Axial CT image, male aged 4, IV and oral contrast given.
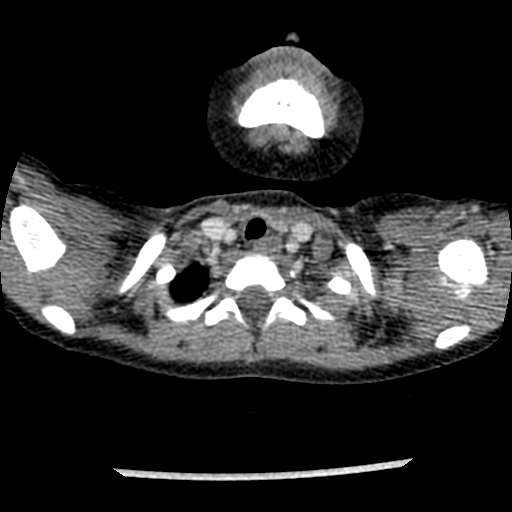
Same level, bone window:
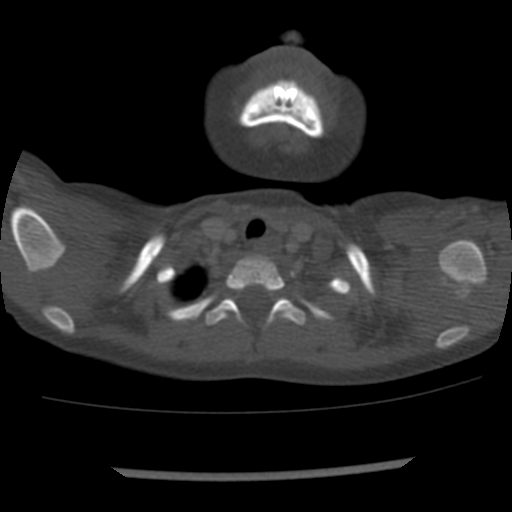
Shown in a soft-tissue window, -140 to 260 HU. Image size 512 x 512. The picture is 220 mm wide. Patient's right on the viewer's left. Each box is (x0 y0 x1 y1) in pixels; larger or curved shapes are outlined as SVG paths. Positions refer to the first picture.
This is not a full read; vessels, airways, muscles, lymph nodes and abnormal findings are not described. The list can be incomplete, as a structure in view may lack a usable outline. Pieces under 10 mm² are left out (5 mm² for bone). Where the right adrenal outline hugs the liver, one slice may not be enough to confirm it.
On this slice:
- Spinal canal: (238 285 271 321)
- Right lung: (171 264 208 301)
- Esophagus: (253 235 281 253)
- Bones: (10 205 65 271); (42 306 74 333); outline M157 234H161L165 239L164 246L161 251L144 272L143 275L134 284L124 291H120V288L132 270L141 249L146 242Z; (156 264 175 284); outline M210 296L215 297L195 319H188L184 322H177L167 315V312L170 309L187 306Z; outline M227 297L231 298L235 302L239 310L242 322L235 317V314L232 311H228V316L226 318L221 319L214 324H206V313L213 309Z; (226 254 284 291); outline M279 79H293L315 97L323 120L324 131L321 136L311 137L286 123H267L246 127L238 121L241 109L249 97L258 88Z; outline M281 297H284L289 300L294 306L300 309L305 314L306 319L302 325L297 324L291 320L281 318L277 315L273 321L266 325V321L272 306L275 301Z; (301 299 333 319); (328 275 351 294); outline M348 244H354L358 246L369 262L373 288L375 291L373 295L364 288L358 275L354 272L349 262L346 253V247Z; (436 326 469 347); (438 240 487 298)
- Skin surface: outline M285 41L304 46L348 81L357 91L363 107L361 136L353 157L338 173L309 189L314 199L338 204L377 194L403 192L440 198L483 199L510 212V305L492 342L465 359L422 373L376 383L324 385L254 377L200 380L159 375L69 351L25 329L2 303L0 282V229L4 211L1 206L19 165L34 159L67 180L104 186L158 205L176 204L234 190L244 181L220 156L210 139L207 127L210 91L218 77L229 68Z